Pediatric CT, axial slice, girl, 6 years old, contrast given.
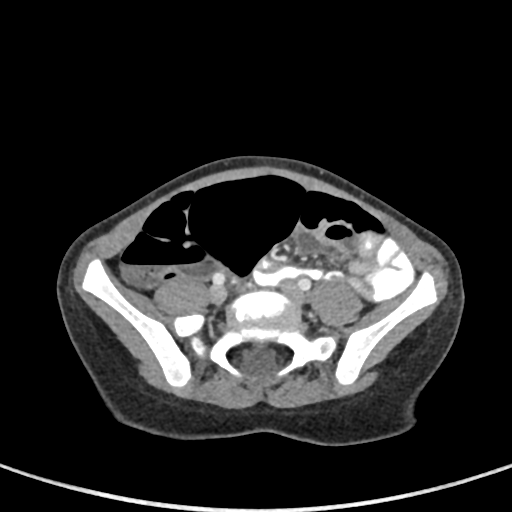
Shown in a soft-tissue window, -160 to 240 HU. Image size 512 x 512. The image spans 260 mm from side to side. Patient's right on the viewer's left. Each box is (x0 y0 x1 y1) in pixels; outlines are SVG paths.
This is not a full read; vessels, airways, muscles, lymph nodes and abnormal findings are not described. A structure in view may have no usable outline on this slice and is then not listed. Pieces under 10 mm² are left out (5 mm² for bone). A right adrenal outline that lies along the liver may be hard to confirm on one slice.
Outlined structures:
Large bowel: outline M259 174H278L296 180L304 186L305 198L292 234L275 245L243 281H238L229 269L226 273L216 271L207 280L173 278L150 288L137 287L121 277L119 261L125 246L145 217L164 199L181 190L195 192L206 184Z; area 37.2 cm²
Small bowel: outline M313 188L353 200L378 217L413 266V280L403 291L387 300L375 302L345 281H319L303 276L287 278L276 285H260L254 280V271L266 258L293 267L350 272L347 259L334 261L321 254L299 253L293 236L308 192Z; area 23.7 cm²
Bone: outline M95 260L100 263L111 283L129 304L142 314L159 322L168 332L189 364V378L184 384H171L152 349L137 329L116 309L83 287L88 267Z; outline M191 315H199L202 317V322L200 326L188 335H180L176 330V320L178 318Z; (193 341 201 352); outline M251 328L276 330L280 332H296L310 342L319 338H330L334 342V347L326 358L309 360L285 372L283 371L292 362L294 352L287 344L275 337H245L230 346L225 353V357L235 371L234 373L212 359L211 351L213 347L225 335L230 332L238 333Z; outline M253 292H274L284 297L286 302L281 312L276 315L268 317L262 316L255 319L249 318L239 320L236 317L234 303L240 297Z; outline M426 273L433 280L435 300L409 314L385 333L370 350L356 377L350 383L340 382L336 371L350 336L390 314L410 295Z
Body surface (skin): outline M238 156L286 158L323 168L423 226L439 237L453 253L463 284V312L459 327L447 355L421 395L410 424L400 434L370 443L338 447L318 446L268 433L176 440L151 435L123 423L110 412L97 393L70 341L58 304L57 278L66 252L84 231L154 190L202 165Z